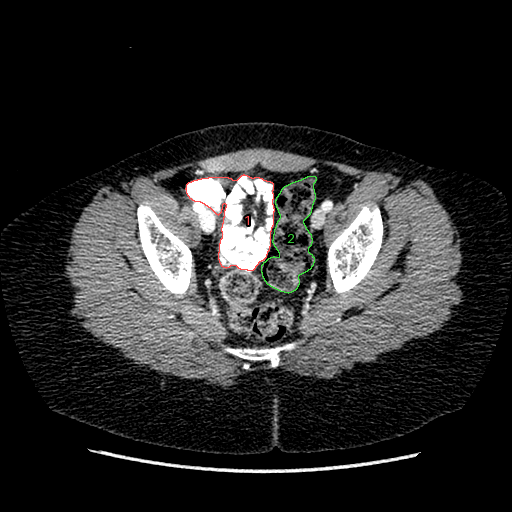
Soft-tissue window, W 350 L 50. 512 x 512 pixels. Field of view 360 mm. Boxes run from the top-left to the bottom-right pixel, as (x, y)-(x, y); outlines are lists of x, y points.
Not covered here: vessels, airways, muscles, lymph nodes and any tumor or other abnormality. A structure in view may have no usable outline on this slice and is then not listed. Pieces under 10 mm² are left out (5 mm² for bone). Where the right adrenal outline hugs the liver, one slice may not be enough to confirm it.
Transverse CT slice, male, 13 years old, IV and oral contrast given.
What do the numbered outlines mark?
1: small intestine
2: large intestine
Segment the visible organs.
- Small intestine: outline (243, 174) (273, 183) (274, 211) (270, 246) (266, 257) (253, 270) (240, 269) (235, 265) (226, 268) (221, 266) (218, 252) (226, 205) (222, 205) (218, 215) (203, 203) (189, 198) (185, 189) (186, 184) (193, 180) (208, 177) (236, 180)
- Rectum: outline (230, 270) (249, 272) (259, 280) (261, 287) (251, 302) (253, 305) (274, 303) (291, 310) (293, 314) (291, 325) (280, 340) (269, 343) (236, 332) (229, 327) (227, 323) (229, 305) (220, 293) (219, 280) (225, 272)
- Large intestine: outline (307, 176) (316, 177) (313, 184) (315, 199) (310, 214) (303, 221) (311, 234) (312, 242) (308, 251) (314, 257) (314, 262) (310, 269) (298, 276) (297, 288) (288, 293) (266, 283) (262, 276) (261, 265) (268, 258) (279, 256) (272, 242) (274, 229) (280, 217) (275, 204) (276, 197) (284, 186)
- Bones: outline (140, 206) (148, 206) (162, 225) (183, 242) (191, 253) (190, 282) (183, 293) (174, 293) (165, 288) (150, 266) (141, 245) (137, 216); outline (289, 344) (292, 344) (292, 347) (281, 349) (277, 353) (278, 361) (275, 366) (272, 365) (272, 361) (269, 358) (249, 359) (240, 357) (228, 351) (228, 349) (241, 350) (242, 352) (244, 350) (269, 350) (283, 348); outline (364, 206) (371, 212) (376, 208) (379, 210) (382, 222) (381, 245) (363, 278) (348, 290) (338, 292) (329, 272) (328, 251) (332, 243) (351, 224)
- Skin surface: outline (234, 121) (277, 121) (327, 130) (430, 166) (471, 174) (500, 192) (510, 217) (510, 294) (487, 363) (470, 394) (456, 410) (412, 433) (357, 449) (299, 454) (272, 451) (232, 457) (138, 443) (71, 419) (49, 405) (20, 354) (2, 298) (1, 230) (41, 199) (76, 180) (179, 134)